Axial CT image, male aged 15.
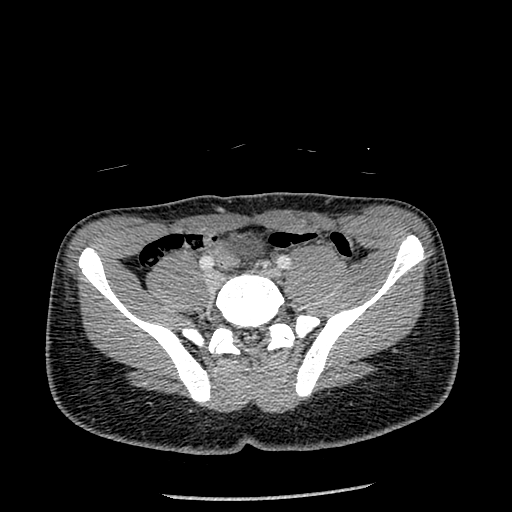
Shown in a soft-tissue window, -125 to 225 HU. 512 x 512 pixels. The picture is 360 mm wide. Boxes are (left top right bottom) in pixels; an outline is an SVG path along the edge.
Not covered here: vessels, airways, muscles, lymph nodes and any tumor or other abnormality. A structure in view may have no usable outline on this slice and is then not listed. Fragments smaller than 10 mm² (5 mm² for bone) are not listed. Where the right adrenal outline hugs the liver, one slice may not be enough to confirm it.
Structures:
- Small intestine: outline M182 231L210 232L216 234L218 238L213 245L203 250L195 251L188 248H179L170 251L151 268H143L138 263V252L145 244L163 234Z
- Large intestine: outline M221 241H224L227 250L239 259V263L233 269L227 271H222L218 268L211 253L213 246Z; outline M281 230L313 231L317 233L318 237L288 250H278L271 247L266 242V237L272 231Z; outline M332 230H339L349 237L353 249V255L350 258L344 257L338 253L329 241L327 236L328 233Z
- Urinary bladder: outline M239 233H249L258 237L264 244V250L262 254L255 258H245L234 254L228 247V241L232 236Z
- Bones: outline M87 248L93 250L99 257L107 283L123 306L138 319L168 329L197 362L205 372L209 383L208 399L198 401L193 398L180 378L169 354L158 341L124 315L84 275L78 263L81 254Z; (183 329 202 345); outline M219 328H225L231 333L233 339L232 342L238 350L237 353H217L215 351H211L208 348L212 335Z; outline M242 275L267 278L274 284L283 298V302L275 314L259 325L238 326L229 321L216 304L218 293L222 287L232 278Z; outline M274 324H285L293 330L294 337L291 346L277 347L273 349H270L268 347L271 341L270 328Z; outline M301 316H312L319 321L301 337L295 330L296 322L298 318Z; outline M409 236H414L419 241L423 249V257L406 270L338 336L329 350L323 368L310 392L306 395H300L296 391L298 372L307 353L328 320L342 311L364 304L378 292L392 270L400 246Z
- Skin surface: outline M267 192L390 198L411 204L431 220L443 245L459 321L457 372L445 400L429 415L386 435L344 447L304 452L264 451L255 447L225 455L157 451L99 437L66 417L50 392L45 349L52 275L58 250L68 231L83 218L103 210L151 206L193 196Z